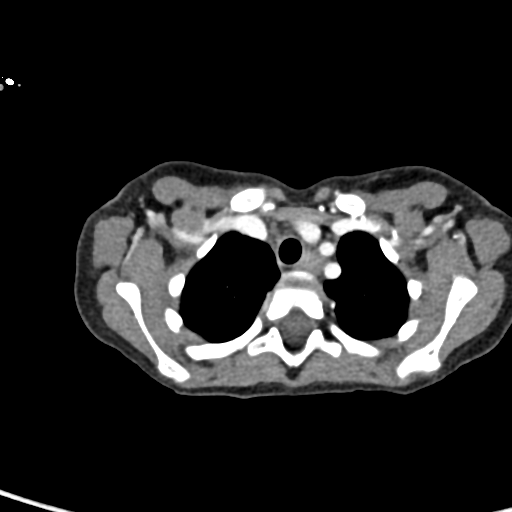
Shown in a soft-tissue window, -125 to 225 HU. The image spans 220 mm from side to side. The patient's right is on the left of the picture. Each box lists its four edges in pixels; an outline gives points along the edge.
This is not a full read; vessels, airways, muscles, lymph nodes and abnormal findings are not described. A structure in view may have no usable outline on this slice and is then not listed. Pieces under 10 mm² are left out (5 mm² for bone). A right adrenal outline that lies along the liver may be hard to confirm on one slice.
Axial CT, male aged 3, contrast given.
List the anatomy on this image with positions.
Right lung: outline (232, 232) (266, 244) (273, 253) (279, 274) (265, 292) (249, 326) (230, 339) (212, 341) (184, 322) (182, 294) (194, 268) (223, 236); about 13.4 cm² on this slice
Spinal canal: outline (296, 311) (308, 317) (311, 324) (311, 329) (301, 344) (292, 345) (285, 340) (281, 330) (281, 323) (282, 320) (288, 314)
Esophagus: left=300, top=252, right=322, bottom=275
Left lung: outline (353, 232) (371, 237) (405, 284) (407, 305) (404, 318) (390, 335) (364, 339) (351, 335) (338, 320) (336, 300) (325, 289) (326, 283) (342, 275) (338, 245) (344, 236); about 11.2 cm² on this slice
Skeleton: outline (121, 282) (132, 283) (137, 287) (140, 295) (140, 312) (145, 328) (160, 350) (187, 372) (189, 375) (187, 378) (179, 381) (174, 377) (168, 376) (160, 371) (158, 367) (158, 357) (140, 326) (134, 311) (129, 303) (118, 293) (116, 289) (116, 286); left=165, top=309, right=181, bottom=332; left=169, top=274, right=184, bottom=296; outline (258, 318) (261, 322) (261, 328) (259, 331) (242, 347) (237, 348) (226, 355) (215, 358) (195, 359) (186, 350) (190, 346) (200, 346) (204, 344) (222, 344) (232, 341) (245, 333); left=197, top=234, right=216, bottom=257; outline (247, 189) (262, 190) (263, 199) (261, 204) (245, 212) (232, 209) (230, 203) (232, 198) (236, 194); outline (273, 327) (278, 331) (284, 349) (292, 356) (301, 353) (305, 349) (308, 338) (314, 330) (319, 330) (321, 332) (321, 335) (325, 342) (338, 344) (340, 346) (339, 354) (337, 356) (334, 356) (319, 346) (316, 346) (297, 365) (288, 364) (273, 351) (262, 351) (251, 355) (248, 352) (248, 346) (256, 339) (265, 336); outline (280, 289) (300, 289) (313, 292) (321, 303) (323, 314) (322, 316) (320, 318) (311, 317) (298, 305) (292, 305) (288, 311) (281, 317) (270, 319) (267, 315) (267, 312) (274, 297) (274, 294) (277, 290); outline (333, 325) (354, 340) (363, 342) (373, 347) (377, 351) (377, 353) (371, 356) (367, 356) (348, 351) (342, 342) (332, 332) (331, 327); left=336, top=194, right=364, bottom=213; left=380, top=240, right=398, bottom=262; outline (457, 277) (468, 279) (474, 284) (477, 290) (462, 307) (439, 347) (437, 353) (439, 362) (438, 367) (430, 371) (410, 371) (401, 377) (397, 372) (401, 363) (409, 355) (433, 341) (439, 334) (445, 321) (448, 296) (454, 280); left=398, top=320, right=417, bottom=340; left=408, top=280, right=421, bottom=299
Outer skin contour: outline (172, 161) (253, 171) (298, 185) (331, 176) (406, 165) (433, 168) (460, 180) (510, 212) (510, 333) (489, 351) (446, 377) (408, 393) (362, 391) (237, 398) (187, 395) (162, 385) (101, 341) (87, 327) (76, 304) (74, 270) (78, 239) (91, 214) (143, 172)